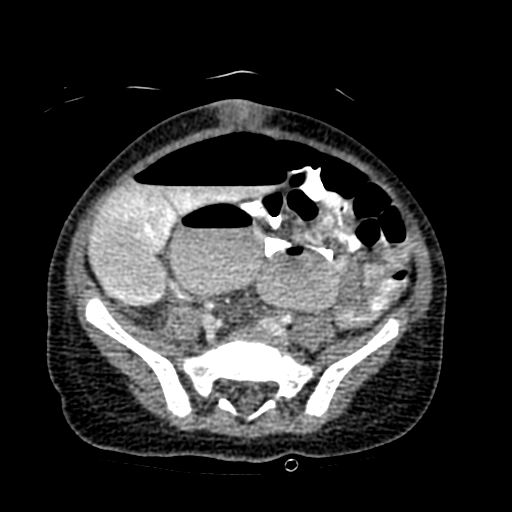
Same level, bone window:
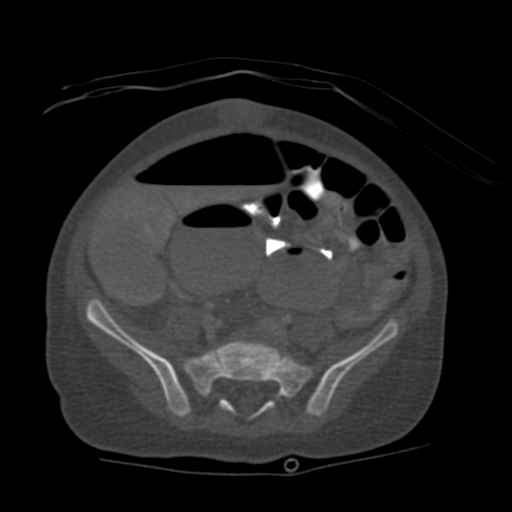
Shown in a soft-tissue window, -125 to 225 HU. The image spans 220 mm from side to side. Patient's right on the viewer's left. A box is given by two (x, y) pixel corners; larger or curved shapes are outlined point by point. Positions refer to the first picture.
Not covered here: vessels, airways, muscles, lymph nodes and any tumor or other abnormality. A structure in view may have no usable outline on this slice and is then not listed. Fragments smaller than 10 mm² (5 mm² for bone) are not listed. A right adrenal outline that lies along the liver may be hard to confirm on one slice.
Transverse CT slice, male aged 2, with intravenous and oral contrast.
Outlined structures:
Large bowel at outline (236, 130) (269, 136) (286, 171) (285, 183) (279, 189) (237, 203) (261, 228) (264, 254) (268, 258) (279, 250) (301, 246) (322, 255) (337, 274) (337, 296) (333, 304) (320, 312) (272, 307) (260, 297) (254, 285) (220, 295) (198, 296) (186, 290) (173, 275) (167, 278) (163, 297) (153, 305) (129, 305) (106, 295) (87, 256) (92, 222) (102, 201) (134, 172) (158, 156) (194, 141). Small bowel at outline (280, 138) (301, 140) (363, 170) (388, 192) (401, 214) (409, 244) (409, 285) (396, 305) (365, 328) (341, 331) (335, 327) (332, 308) (339, 296) (340, 275) (328, 256) (304, 244) (285, 245) (267, 255) (266, 236) (260, 221) (240, 205) (286, 186) (288, 170) (276, 143). Bone at outline (94, 298) (102, 303) (115, 322) (128, 335) (165, 358) (172, 365) (178, 381) (187, 396) (190, 408) (188, 413) (184, 416) (179, 416) (169, 409) (160, 381) (149, 364) (131, 348) (87, 319) (86, 306); outline (237, 340) (258, 342) (275, 348) (281, 356) (289, 356) (297, 364) (309, 368) (311, 376) (290, 397) (277, 396) (280, 385) (274, 380) (240, 380) (224, 377) (217, 377) (211, 382) (207, 395) (201, 394) (184, 369) (185, 361); (219, 398)-(235, 413); outline (269, 400) (272, 400) (274, 402) (274, 406) (272, 408) (268, 408) (255, 417) (249, 418); outline (390, 319) (395, 320) (398, 324) (396, 335) (371, 351) (346, 372) (336, 386) (326, 409) (320, 415) (318, 416) (307, 413) (306, 408) (308, 401) (325, 371) (331, 365) (365, 346). Body surface (skin): outline (225, 99) (249, 100) (292, 110) (341, 130) (375, 155) (399, 179) (433, 228) (443, 256) (447, 284) (439, 378) (431, 401) (419, 420) (406, 433) (387, 444) (337, 457) (293, 458) (264, 463) (194, 457) (147, 458) (114, 453) (88, 443) (72, 429) (64, 416) (47, 365) (46, 288) (52, 253) (68, 214) (95, 177) (141, 134) (177, 113).